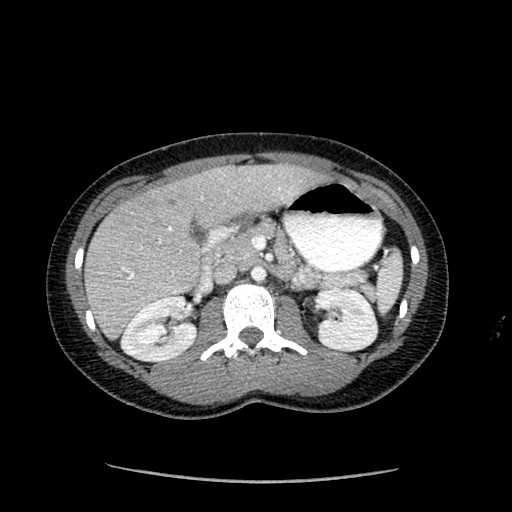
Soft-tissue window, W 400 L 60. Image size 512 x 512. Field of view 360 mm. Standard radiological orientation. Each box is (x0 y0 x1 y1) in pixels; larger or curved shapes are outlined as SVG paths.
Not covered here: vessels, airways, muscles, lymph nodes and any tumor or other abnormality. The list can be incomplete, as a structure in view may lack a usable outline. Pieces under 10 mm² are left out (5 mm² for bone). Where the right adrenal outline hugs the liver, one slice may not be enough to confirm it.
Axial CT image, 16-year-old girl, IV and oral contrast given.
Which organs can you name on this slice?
Liver, right kidney, gallbladder, duodenum, pancreas, spinal canal, stomach, small intestine, left kidney and spleen.
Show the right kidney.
Outline M175 296H182L185 299L181 318L191 322L196 328L192 344L181 353L163 360L141 361L126 354L121 348L120 341L135 315L158 300Z.
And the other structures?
Liver: outline M266 164L295 165L329 178L311 185L273 209L245 213L207 229L193 221L189 226L190 234L199 250L195 284L183 293L144 303L118 336L108 338L94 318L84 282L86 257L101 221L128 200L182 178L221 166Z
Gallbladder: (191 223 205 241)
Duodenum: outline M225 225H230L233 228V232L218 242L213 249V287L208 293L204 295H197L194 292L200 274L202 246L210 231Z; outline M279 231L283 232L285 240L295 258V268L289 280H283L272 275L267 271L264 266L258 263H253L245 271L239 269V265L252 256L260 258L271 264H274L277 261V259L273 250L277 239V233Z
Pancreas: outline M262 222H273L277 225L275 236L272 239L265 235H254L250 239L252 251L249 256L232 265H223L217 262L214 253L216 248L220 244L232 236Z; outline M302 264L312 272L317 271L324 274H342L357 270L364 271L367 274L368 279L374 288L373 301L372 302L360 289L354 287L332 286L319 288L304 282L302 279L304 275V270L301 266Z
Spinal canal: outline M246 328H256L261 331V339L252 344H248L242 341L239 338V333Z
Stomach: outline M332 181L344 184L376 207L384 226L383 238L372 257L360 266L340 273L325 272L308 263L293 246L282 224L283 210L290 202L307 190Z
Small intestine: outline M300 269V280L310 287L308 289L294 290L290 287V285L294 276Z
Left kidney: outline M335 288H346L359 292L370 305L377 323V333L369 345L356 350H337L320 342L318 327L324 320L326 313L323 309L314 307V300L320 291Z
Spleen: outline M395 248L400 254L402 263L401 287L390 309L382 315L378 310L376 297L378 274L384 259Z
Skeleton: (74 248 83 268); (86 310 95 329); outline M238 285L260 286L269 293L273 299L274 329L284 339L304 348L305 354L287 346L279 351L258 347L257 344L263 337V332L259 328L249 325L238 334L246 346L239 349L234 356H228L223 350L218 349L206 359H201V355L209 347L227 335L223 305L230 290Z; (399 300 407 317); (411 246 419 264)
Outer skin contour: outline M228 132L309 134L351 146L394 172L419 197L432 216L445 248L449 276L443 329L424 361L401 384L376 401L331 413L252 403L216 417L177 419L144 411L112 397L83 375L60 347L48 313L46 270L56 232L77 198L108 170L134 156L175 142Z